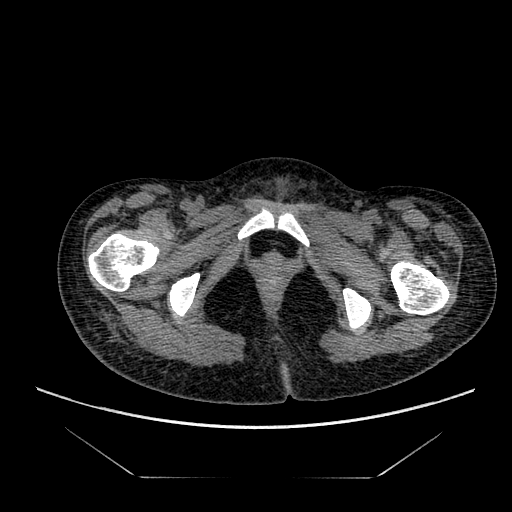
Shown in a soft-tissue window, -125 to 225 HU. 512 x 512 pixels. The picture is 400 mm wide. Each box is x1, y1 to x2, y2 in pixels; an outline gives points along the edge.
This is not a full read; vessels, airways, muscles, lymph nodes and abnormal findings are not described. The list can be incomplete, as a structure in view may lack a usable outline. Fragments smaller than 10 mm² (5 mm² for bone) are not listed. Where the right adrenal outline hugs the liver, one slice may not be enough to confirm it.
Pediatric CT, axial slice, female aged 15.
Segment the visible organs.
Rectum: x1=257 y1=268 x2=285 y2=315; 5.9 cm²
Right proximal femur: outline [113, 234, 121, 234, 133, 240, 148, 241, 158, 249, 156, 261, 149, 267, 132, 275, 129, 278, 129, 286, 123, 291, 103, 286, 95, 279, 89, 269, 88, 257]; 16.2 cm²
Left proximal femur: x1=390 y1=262 x2=448 y2=314; 13.3 cm²
Other bones: x1=170 y1=273 x2=199 y2=315; outline [264, 210, 269, 212, 272, 216, 273, 226, 261, 228, 245, 237, 239, 238, 238, 233, 240, 230, 252, 218]; outline [284, 214, 290, 214, 294, 218, 308, 240, 307, 245, 288, 231, 278, 226, 278, 221, 280, 217]; x1=343 y1=288 x2=370 y2=327
Skin surface: outline [272, 157, 309, 162, 358, 190, 415, 186, 443, 192, 464, 204, 481, 225, 495, 266, 495, 299, 479, 331, 446, 359, 412, 379, 372, 393, 327, 401, 288, 400, 272, 405, 206, 403, 148, 389, 107, 368, 79, 337, 60, 296, 58, 252, 66, 225, 77, 207, 95, 191, 116, 182, 136, 178, 205, 180, 244, 162]